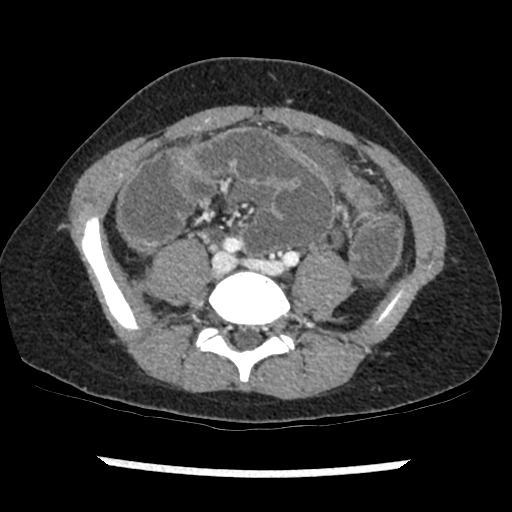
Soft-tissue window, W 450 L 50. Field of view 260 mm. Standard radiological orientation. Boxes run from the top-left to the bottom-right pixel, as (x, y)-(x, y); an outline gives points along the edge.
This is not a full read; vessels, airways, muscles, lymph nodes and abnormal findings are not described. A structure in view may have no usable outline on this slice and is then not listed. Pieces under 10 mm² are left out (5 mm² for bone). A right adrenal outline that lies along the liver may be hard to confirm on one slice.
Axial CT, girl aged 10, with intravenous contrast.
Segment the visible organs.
Small intestine: outline (238, 127) (259, 128) (276, 134) (297, 146) (319, 166) (327, 176) (334, 195) (333, 219) (326, 231) (300, 245) (255, 256) (246, 255) (241, 237) (256, 216) (255, 200) (250, 197) (228, 207) (224, 200) (236, 176) (214, 177) (204, 173) (192, 165) (186, 152) (204, 140). Large intestine: outline (165, 150) (183, 152) (190, 165) (213, 180) (219, 191) (214, 195) (204, 195) (195, 202) (184, 227) (175, 237) (154, 251) (142, 253) (128, 245) (120, 233) (118, 197) (136, 167) (147, 157); (340, 173)-(384, 210); outline (383, 211) (397, 212) (403, 219) (402, 238) (396, 266) (391, 273) (384, 277) (371, 280) (360, 279) (355, 277) (348, 267) (350, 242) (371, 217). Bones at outline (94, 217) (97, 218) (99, 224) (101, 248) (106, 264) (113, 280) (133, 314) (137, 326) (135, 329) (124, 327) (113, 316) (106, 303) (100, 283) (83, 252) (81, 244) (85, 225) (88, 220); outline (206, 328) (215, 329) (217, 331) (216, 334) (222, 337) (226, 345) (237, 352) (254, 350) (270, 338) (274, 336) (279, 338) (281, 335) (288, 336) (292, 340) (294, 346) (292, 349) (285, 352) (270, 354) (259, 359) (252, 365) (247, 381) (242, 381) (237, 366) (228, 357) (212, 351) (202, 351) (196, 345) (199, 334); outline (240, 272) (254, 272) (271, 280) (280, 289) (289, 304) (286, 313) (264, 324) (235, 323) (223, 318) (212, 306) (209, 298) (224, 280); outline (400, 292) (401, 293) (399, 297) (387, 315) (380, 321) (378, 321) (388, 305). Skin surface at outline (231, 56) (303, 62) (349, 80) (395, 119) (447, 181) (487, 255) (501, 305) (499, 330) (491, 353) (469, 380) (435, 397) (377, 413) (243, 424) (152, 411) (94, 397) (47, 375) (25, 360) (1, 300) (1, 246) (73, 152) (130, 97) (176, 68) (204, 59).